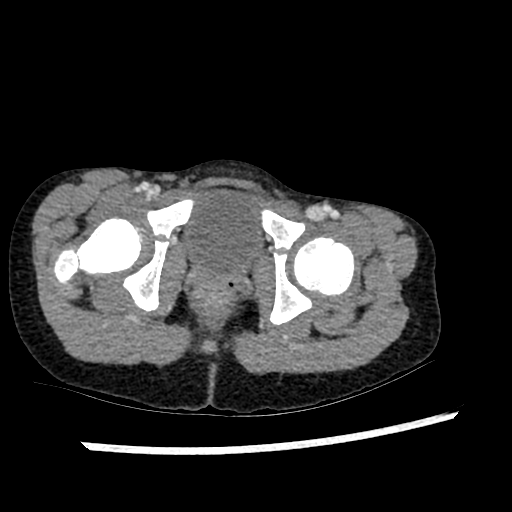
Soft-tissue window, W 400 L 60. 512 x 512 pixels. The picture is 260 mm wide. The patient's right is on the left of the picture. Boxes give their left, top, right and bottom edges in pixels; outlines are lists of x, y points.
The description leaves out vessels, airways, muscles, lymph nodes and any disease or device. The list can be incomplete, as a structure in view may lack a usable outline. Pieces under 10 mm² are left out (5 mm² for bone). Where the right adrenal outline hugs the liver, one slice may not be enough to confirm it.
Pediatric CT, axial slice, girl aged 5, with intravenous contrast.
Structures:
| Label | Position |
|---|---|
| Upper right femur | outline (114, 217) (128, 220) (140, 234) (141, 248) (134, 263) (126, 269) (111, 272) (87, 273) (78, 269) (67, 282) (59, 281) (54, 270) (58, 255) (65, 249) (78, 248) (102, 221) |
| Bladder | outline (211, 188) (250, 192) (263, 200) (260, 221) (265, 249) (253, 259) (244, 273) (216, 274) (198, 265) (190, 257) (183, 227) (190, 218) (195, 192) |
| Uterus with cervix | outline (195, 265) (217, 276) (246, 276) (252, 285) (251, 293) (242, 301) (235, 301) (228, 293) (222, 291) (200, 291) (189, 296) (183, 290) (183, 282) (188, 272) |
| Rectum | outline (201, 293) (222, 293) (227, 295) (234, 305) (232, 312) (225, 318) (216, 321) (205, 318) (198, 312) (194, 302) (195, 297) |
| Head of the left femur | outline (320, 237) (331, 238) (340, 242) (348, 248) (353, 257) (354, 267) (351, 281) (345, 291) (337, 296) (324, 295) (304, 287) (295, 273) (294, 261) (300, 248) (309, 241) |
| Remaining bones | outline (156, 240) (160, 242) (166, 241) (168, 244) (160, 273) (158, 286) (158, 306) (153, 310) (147, 311) (135, 303) (131, 294) (124, 287) (123, 283) (128, 276) (134, 274) (151, 261) (155, 252); outline (186, 199) (191, 200) (192, 202) (190, 214) (187, 221) (185, 223) (175, 226) (171, 230) (169, 237) (166, 237) (164, 234) (160, 233) (156, 235) (148, 221) (148, 212) (160, 210) (162, 208) (165, 208); outline (264, 210) (272, 211) (287, 220) (302, 223) (304, 225) (304, 230) (288, 249) (284, 247) (275, 247) (274, 239) (264, 229) (262, 224) (262, 212); outline (274, 253) (278, 255) (286, 255) (285, 272) (288, 281) (311, 302) (311, 306) (308, 309) (280, 324) (275, 324) (270, 320) (270, 314) (274, 305) (276, 288) |
| Body surface (skin) | outline (213, 160) (251, 164) (296, 190) (383, 206) (416, 221) (431, 239) (435, 253) (440, 330) (432, 352) (419, 364) (381, 385) (345, 399) (294, 412) (238, 414) (212, 409) (196, 412) (159, 410) (81, 389) (48, 373) (23, 343) (14, 322) (9, 295) (8, 257) (12, 230) (30, 194) (48, 178) (73, 169) (110, 166) (168, 171) |